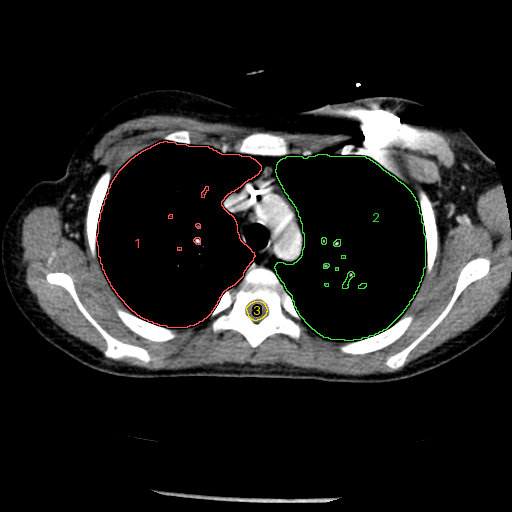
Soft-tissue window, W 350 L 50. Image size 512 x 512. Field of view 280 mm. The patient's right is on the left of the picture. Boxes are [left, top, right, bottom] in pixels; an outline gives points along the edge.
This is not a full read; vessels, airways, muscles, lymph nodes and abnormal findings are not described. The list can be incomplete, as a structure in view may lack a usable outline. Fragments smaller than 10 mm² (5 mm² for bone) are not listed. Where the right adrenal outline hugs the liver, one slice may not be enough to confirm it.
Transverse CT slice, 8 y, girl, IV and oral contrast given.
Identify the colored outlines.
1: right lung
2: left lung
3: vertebral canal
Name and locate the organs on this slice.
Right lung: outline 163,141 208,146 222,154 250,156 261,165 257,175 221,202 234,217 240,239 255,256 243,276 222,293 211,313 187,327 159,325 132,311 110,285 100,263 96,241 102,205 118,171 135,155
Vertebral canal: outline 254,301 263,302 267,308 266,314 262,318 257,320 251,319 248,316 246,310 246,307
Esophagus: [259, 246, 273, 264]
Left lung: outline 317,154 369,158 411,191 421,214 425,267 419,286 403,312 386,329 361,339 330,339 312,329 299,315 292,296 274,268 277,262 295,262 304,246 298,212 276,176 276,164 286,156 306,158
Bone: outline 50,273 64,273 68,275 72,281 73,288 79,302 90,317 112,338 123,344 143,349 146,352 149,359 146,361 131,355 123,355 119,357 112,357 107,355 106,352 108,350 108,343 106,339 101,332 84,315 71,294 63,286 58,284 52,284 47,280 47,276; outline 106,175 108,176 107,188 99,208 92,248 90,246 87,234 88,211 96,186 100,180; outline 120,313 128,314 162,328 170,335 170,337 163,341 154,341 144,337 128,326 120,316; [167, 132, 189, 142]; outline 241,291 252,294 260,291 277,294 280,299 279,306 281,314 298,327 299,334 293,336 288,333 276,332 266,336 254,346 242,333 235,329 215,329 214,324 220,318 230,314 237,299 236,296 with a hole 254,299 262,300 269,310 269,314 258,324 254,324 245,314 246,305; [214, 292, 230, 313]; outline 255,135 268,135 281,139 283,142 280,146 285,148 285,152 281,154 262,154 242,151 241,148 244,141 250,136; [247, 269, 276, 283]; [284, 296, 296, 315]; [342, 144, 368, 155]; outline 404,319 409,319 410,321 408,325 400,336 387,345 379,349 362,354 347,352 344,350 346,347 352,344 371,338 388,330; outline 478,259 484,259 488,261 489,269 487,273 480,278 470,282 459,293 444,317 408,352 403,363 399,367 393,369 388,366 387,362 391,357 410,346 441,315 453,297 461,271 470,262; outline 423,196 428,201 431,207 436,230 436,253 433,263 430,267 428,260 426,229 421,207 421,201
Body surface (skin): outline 165,89 193,92 239,108 269,113 299,112 366,97 395,97 452,121 493,164 510,210 510,299 496,328 469,350 434,369 400,380 375,383 255,377 124,377 88,367 52,345 24,317 1,278 1,228 31,188 63,171 82,138 108,110 137,94